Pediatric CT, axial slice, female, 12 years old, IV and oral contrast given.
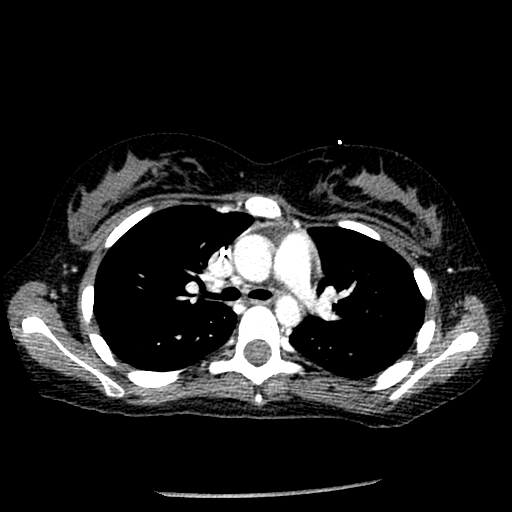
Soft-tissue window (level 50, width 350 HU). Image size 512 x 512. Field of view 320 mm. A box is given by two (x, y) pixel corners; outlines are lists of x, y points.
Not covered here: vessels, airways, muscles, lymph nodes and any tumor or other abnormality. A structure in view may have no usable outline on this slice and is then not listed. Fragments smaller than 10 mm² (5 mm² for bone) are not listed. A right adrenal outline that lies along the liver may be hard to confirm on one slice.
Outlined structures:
Spinal canal: (243, 338)-(272, 366). Right lung at outline (178, 206) (201, 206) (219, 214) (237, 212) (251, 218) (239, 234) (213, 251) (204, 264) (200, 261) (198, 271) (184, 267) (182, 269) (192, 278) (183, 286) (183, 293) (173, 296) (175, 300) (191, 305) (198, 301) (220, 302) (235, 315) (235, 323) (227, 338) (215, 348) (203, 349) (176, 367) (144, 369) (120, 357) (104, 337) (94, 311) (96, 276) (110, 249) (130, 229) (157, 212); (214, 291)-(229, 299). Left lung at outline (315, 228) (351, 230) (390, 249) (408, 266) (423, 302) (421, 323) (404, 351) (388, 365) (368, 375) (336, 373) (303, 353) (290, 340) (295, 329) (309, 317) (324, 322) (342, 320) (344, 318) (335, 306) (358, 284) (354, 278) (341, 289) (331, 283) (319, 288) (326, 274) (318, 243) (311, 232). Thymus at outline (269, 221) (284, 221) (294, 225) (295, 227) (287, 233) (278, 246) (264, 234) (249, 232) (250, 230) (260, 224). Esophagus: (242, 299)-(261, 306). Right breast at outline (128, 150) (141, 157) (178, 150) (198, 160) (203, 166) (203, 172) (186, 181) (139, 191) (105, 216) (83, 243) (75, 243) (66, 226) (72, 190) (82, 179). Left breast at outline (345, 165) (379, 170) (405, 180) (425, 192) (435, 204) (441, 219) (443, 248) (437, 250) (421, 244) (410, 229) (383, 215) (315, 192) (317, 182) (325, 174). The skeleton is at outline (32, 316) (38, 317) (48, 327) (53, 336) (71, 354) (97, 370) (119, 386) (123, 391) (122, 394) (119, 395) (121, 392) (116, 387) (109, 384) (108, 386) (110, 392) (113, 394) (109, 395) (106, 392) (102, 382) (95, 374) (66, 355) (50, 338) (44, 334) (39, 332) (30, 332) (25, 334) (25, 332) (22, 329) (22, 321) (25, 318); (81, 286)-(93, 321); outline (90, 334) (97, 334) (103, 339) (110, 351) (111, 356) (115, 362) (115, 365) (110, 365) (106, 363) (100, 357) (92, 345); outline (148, 207) (151, 208) (151, 210) (145, 216) (132, 225) (111, 245) (106, 246) (105, 243) (108, 236) (118, 225) (132, 214); (128, 371)-(178, 387); outline (255, 306) (263, 306) (270, 311) (277, 324) (280, 338) (286, 338) (291, 347) (290, 350) (287, 350) (280, 345) (280, 358) (285, 362) (297, 365) (299, 368) (291, 373) (278, 372) (272, 374) (258, 384) (237, 371) (212, 372) (210, 365) (213, 362) (228, 361) (235, 355) (242, 317) with a hole (256, 338) (265, 340) (269, 344) (272, 353) (267, 362) (259, 367) (253, 366) (243, 356) (244, 346); (246, 197)-(279, 217); outline (344, 221) (353, 221) (367, 226) (372, 229) (379, 236) (379, 238) (377, 239) (371, 237) (355, 229) (343, 227) (339, 223); outline (402, 361) (410, 361) (412, 362) (412, 366) (410, 370) (400, 380) (386, 388) (373, 389) (378, 383) (378, 378) (388, 368); outline (466, 332) (474, 332) (477, 335) (478, 340) (475, 345) (468, 350) (450, 354) (435, 364) (398, 397) (394, 399) (390, 398) (392, 394) (400, 388) (419, 369) (435, 358) (439, 357) (460, 334); (414, 268)-(432, 298); (417, 320)-(434, 353). Outer skin contour at outline (158, 132) (202, 136) (261, 162) (332, 144) (371, 145) (398, 152) (425, 169) (457, 206) (503, 305) (497, 339) (477, 381) (449, 402) (406, 425) (393, 428) (373, 428) (342, 419) (320, 417) (134, 417) (77, 407) (42, 393) (14, 339) (1, 297) (1, 278) (33, 247) (58, 192) (85, 161) (121, 140).